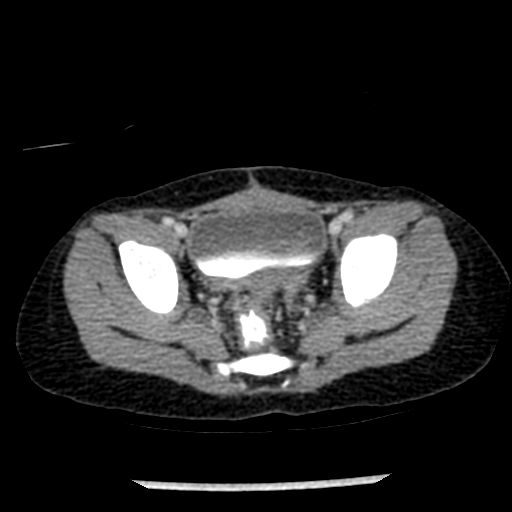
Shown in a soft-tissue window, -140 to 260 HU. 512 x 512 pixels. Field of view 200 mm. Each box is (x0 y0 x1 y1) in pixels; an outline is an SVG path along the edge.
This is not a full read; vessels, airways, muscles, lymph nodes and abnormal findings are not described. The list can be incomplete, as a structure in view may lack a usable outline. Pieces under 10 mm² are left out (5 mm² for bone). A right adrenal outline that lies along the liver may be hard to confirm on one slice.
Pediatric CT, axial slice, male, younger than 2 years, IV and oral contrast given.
Structures:
| Structure | Location |
|---|---|
| Urinary bladder | outline M247 207L302 208L316 212L325 226V254L306 267L263 269L235 280L219 279L198 271L188 255L187 231L190 224L210 212Z |
| Rectum | (235 295 273 351) |
| Bones | outline M128 240L159 248L171 258L177 274L178 294L175 305L167 313H158L147 308L128 283L119 252V246Z; (218 353 291 375); outline M379 234L391 236L396 241L397 255L393 273L388 284L378 295L354 307L346 300L343 292L340 270L341 258L347 245L353 239Z |
| Skin surface | outline M250 166H287L326 172L378 186H406L430 196L470 223L497 255L509 279L501 325L486 364L472 377L450 389L411 401L384 406L344 407L301 415L276 412L237 420L161 417L97 407L50 393L38 386L16 343L18 314L47 254L74 223L87 210L111 198L139 194L209 170Z |